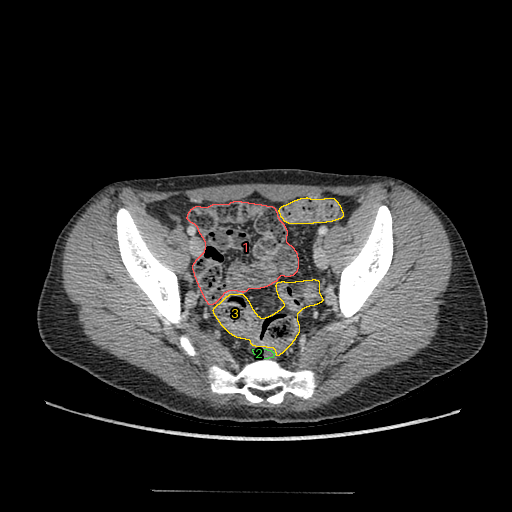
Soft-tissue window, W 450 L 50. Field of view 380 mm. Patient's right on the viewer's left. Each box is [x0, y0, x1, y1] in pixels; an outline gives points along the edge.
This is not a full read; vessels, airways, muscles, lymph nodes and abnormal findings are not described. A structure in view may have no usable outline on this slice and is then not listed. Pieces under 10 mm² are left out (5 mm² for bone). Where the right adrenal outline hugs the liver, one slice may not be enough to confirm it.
CT, axial slice, 15-year-old male, IV and oral contrast given.
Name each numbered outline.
1: small intestine
2: rectum
3: large intestine
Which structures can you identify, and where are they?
Small intestine: outline 233,201 275,208 287,230 286,241 297,253 298,268 293,275 281,275 267,286 243,292 229,290 215,303 208,304 192,269 204,251 205,242 197,227 186,217 195,206 207,207
Large intestine: outline 312,279 319,281 319,292 323,300 303,308 297,314 299,332 279,355 276,355 272,347 255,346 248,339 229,333 212,310 229,294 243,294 257,315 264,318 284,305 276,291 277,282; [278, 197, 343, 223]
Rectum: [252, 349, 274, 358]
Skeleton: outline 122,208 130,214 154,257 169,268 177,278 180,302 180,319 177,323 170,322 168,324 164,321 163,316 156,313 155,306 143,290 137,286 122,261 116,223 117,213; [180, 337, 194, 355]; outline 262,360 275,362 281,369 290,372 305,370 311,372 314,385 312,394 305,398 287,391 279,403 272,403 267,399 279,393 284,388 282,385 277,385 270,389 249,386 247,390 252,395 261,398 260,402 251,402 244,394 239,392 219,393 212,390 211,386 216,379 210,376 213,375 210,370 213,366 235,377 247,365; outline 380,206 385,206 389,210 392,219 392,258 388,270 363,305 351,316 346,317 339,304 341,273 363,247
Outer skin contour: outline 272,169 387,176 409,184 434,202 459,234 481,291 487,325 478,352 448,373 367,411 319,423 282,425 208,421 174,413 112,387 50,351 40,334 37,315 54,246 73,215 99,190 122,180